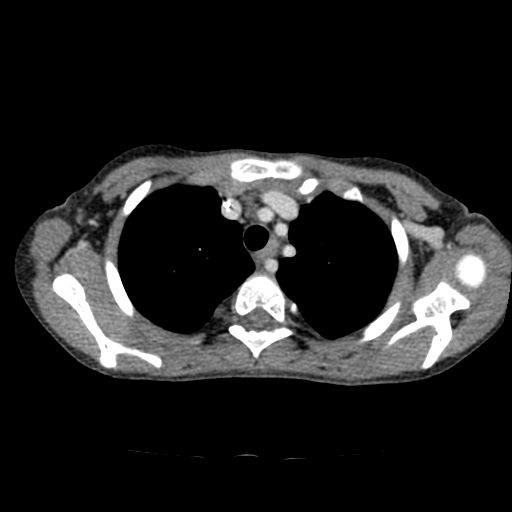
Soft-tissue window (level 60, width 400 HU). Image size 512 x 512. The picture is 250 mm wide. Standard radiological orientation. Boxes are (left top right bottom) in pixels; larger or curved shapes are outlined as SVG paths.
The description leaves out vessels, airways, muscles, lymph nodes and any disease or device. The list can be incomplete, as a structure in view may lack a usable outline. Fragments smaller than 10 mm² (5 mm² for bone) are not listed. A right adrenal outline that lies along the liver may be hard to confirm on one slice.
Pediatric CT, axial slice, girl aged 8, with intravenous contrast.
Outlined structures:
[{"structure": "right lung", "location": ["outline M174 186L211 188L219 199L221 216L239 225L241 244L253 263V270L214 307L207 320L196 329L185 332L168 329L147 317L132 302L120 273V240L130 215L153 194Z"]},
{"structure": "vertebral canal", "location": ["(246 309 271 327)"]},
{"structure": "esophagus", "location": ["(254 243 277 261)"]},
{"structure": "left lung", "location": ["outline M325 192L346 202H356L379 219L393 241L397 257L395 273L381 308L365 324L336 337L323 335L308 322L276 276L280 262L297 253L288 235L290 226L305 206Z"]},
{"structure": "bone", "location": ["outline M64 274L70 275L83 288L85 300L90 307L95 322L108 339L125 348L154 355L160 359L161 364L158 367L138 355L128 352H117L114 355L115 365L113 367L103 365L100 361L101 350L96 339L86 327L77 311L53 289L54 280Z", "outline M108 263H110L118 273L121 284L131 306V312L129 314H126L120 308L110 289L106 270V266Z", "(124 182 150 213)", "outline M235 325L241 326L246 332H273L277 329L278 330L284 328L288 330L290 333L287 336L277 339L264 347L257 356H255L248 346L229 331V328Z", "(231 159 300 180)", "(235 276 284 320)", "(300 179 317 193)", "(344 188 361 200)", "outline M396 303L398 305V310L388 326L375 338L366 339L365 338L367 330L370 325Z", "outline M440 282L446 283L463 296L469 302V305L466 308L454 310L449 315L448 319L452 332L451 338L434 362L428 367H424L423 363L431 347L432 340L437 334L433 324L420 326L392 343H390V340L395 333L417 319L414 311L415 304L423 297L429 295Z", "(391 220 408 259)", "(458 256 483 285)"]},
{"structure": "body surface (skin)", "location": ["outline M148 144L196 150L253 149L339 157L368 156L409 166L510 237V302L501 322L485 342L445 371L425 379L394 384L347 386L280 378L147 381L111 377L85 366L48 333L26 304L15 277L16 251L24 234L40 215L78 189L119 154Z"]}]